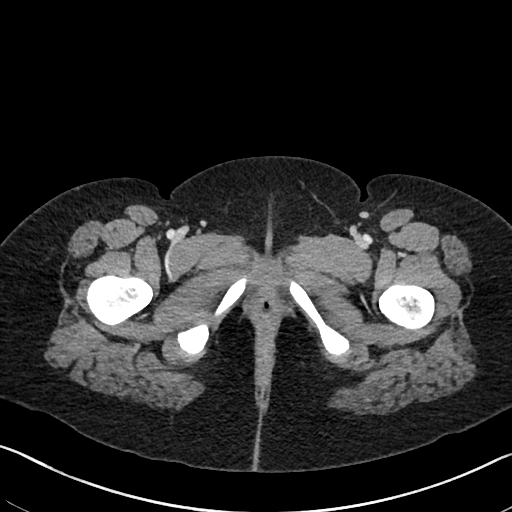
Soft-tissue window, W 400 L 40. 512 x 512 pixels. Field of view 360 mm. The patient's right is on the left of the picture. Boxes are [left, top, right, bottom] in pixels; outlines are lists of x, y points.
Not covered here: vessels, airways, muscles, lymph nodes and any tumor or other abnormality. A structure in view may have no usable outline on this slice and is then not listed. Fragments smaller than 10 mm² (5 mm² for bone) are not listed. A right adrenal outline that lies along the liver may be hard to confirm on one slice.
CT, axial slice, girl, 9 years old, with contrast.
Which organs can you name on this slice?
Rectum, right proximal femur and left proximal femur.
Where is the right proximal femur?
At [87, 275, 152, 325].
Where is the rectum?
At [257, 296, 274, 320].
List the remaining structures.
- Left proximal femur: [378, 284, 434, 328]
- Other bones: [178, 325, 208, 354]; outline 242,278 245,279 243,291 234,302 223,311 217,314 216,311 229,288; outline 292,282 296,283 306,293 323,322 347,340 348,348 344,352 340,354 335,354 329,352 326,349 322,341 319,328 316,323 292,295 290,291 290,285
- Skin surface: outline 256,156 315,160 340,170 362,186 388,174 427,178 476,198 510,221 511,410 422,449 382,461 330,471 266,475 204,471 116,451 81,436 54,417 0,399 1,239 40,206 82,184 109,178 136,178 169,192 207,168